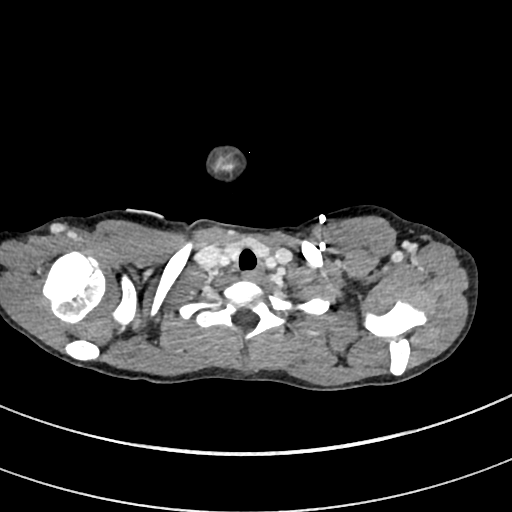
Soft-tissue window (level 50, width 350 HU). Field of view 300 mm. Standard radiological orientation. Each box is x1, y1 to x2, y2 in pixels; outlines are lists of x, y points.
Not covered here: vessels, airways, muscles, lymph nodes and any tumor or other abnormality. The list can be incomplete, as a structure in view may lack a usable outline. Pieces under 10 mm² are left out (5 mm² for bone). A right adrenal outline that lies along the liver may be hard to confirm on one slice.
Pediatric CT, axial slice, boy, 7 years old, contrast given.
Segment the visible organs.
Spinal canal: outline [239, 310, 251, 311, 256, 318, 254, 325, 248, 328, 241, 328, 237, 326, 233, 321, 233, 316]
Esophagus: x1=241 y1=269 x2=263 y2=279
Bones: outline [71, 252, 78, 252, 86, 258, 95, 260, 104, 279, 104, 291, 97, 304, 75, 322, 63, 320, 57, 316, 52, 309, 51, 300, 43, 292, 48, 274, 54, 263]; outline [78, 340, 84, 340, 96, 346, 98, 349, 97, 356, 89, 359, 78, 359, 69, 354, 66, 350, 67, 345]; outline [124, 277, 128, 279, 132, 284, 135, 290, 136, 298, 134, 315, 127, 323, 122, 323, 117, 320, 113, 314, 122, 300, 122, 281]; outline [189, 243, 191, 244, 191, 248, 185, 264, 166, 292, 159, 307, 155, 313, 152, 314, 151, 312, 154, 298, 162, 274, 168, 262, 178, 251]; x1=180 y1=303 x2=216 y2=318; outline [228, 304, 231, 304, 235, 308, 235, 310, 230, 314, 231, 325, 229, 326, 225, 324, 212, 324, 205, 327, 197, 322, 196, 319, 198, 315, 201, 313, 217, 312, 225, 309]; outline [242, 281, 250, 282, 256, 285, 259, 288, 260, 292, 253, 295, 248, 301, 245, 301, 243, 304, 240, 304, 227, 297, 224, 292, 227, 288, 235, 283]; outline [260, 302, 262, 302, 271, 313, 282, 319, 283, 322, 277, 326, 273, 326, 255, 335, 247, 337, 255, 329, 260, 321, 259, 315, 253, 310, 253, 308]; x1=269 y1=296 x2=290 y2=309; outline [315, 298, 319, 298, 329, 303, 328, 308, 323, 313, 310, 313, 299, 307, 300, 305]; outline [304, 241, 313, 244, 321, 254, 322, 264, 320, 266, 312, 266, 304, 256, 302, 252, 302, 242]; outline [398, 301, 406, 303, 415, 310, 422, 312, 426, 319, 425, 321, 422, 324, 415, 325, 395, 336, 378, 336, 366, 327, 365, 323, 368, 314, 382, 316, 390, 311]; outline [401, 339, 405, 339, 408, 342, 410, 352, 404, 370, 397, 375, 390, 370, 391, 356, 389, 348, 390, 343, 392, 341, 397, 343]
Skin surface: outline [355, 205, 380, 206, 437, 230, 462, 247, 473, 259, 477, 270, 475, 312, 462, 341, 441, 362, 400, 385, 311, 391, 271, 381, 198, 379, 155, 383, 126, 379, 64, 361, 1, 320, 1, 230, 26, 230, 56, 218, 120, 209, 147, 210, 180, 221, 215, 220, 271, 228, 297, 224]; outline [223, 147, 233, 148, 241, 155, 243, 159, 243, 167, 240, 173, 231, 180, 218, 179, 211, 173, 208, 166, 208, 161, 212, 153, 217, 149]